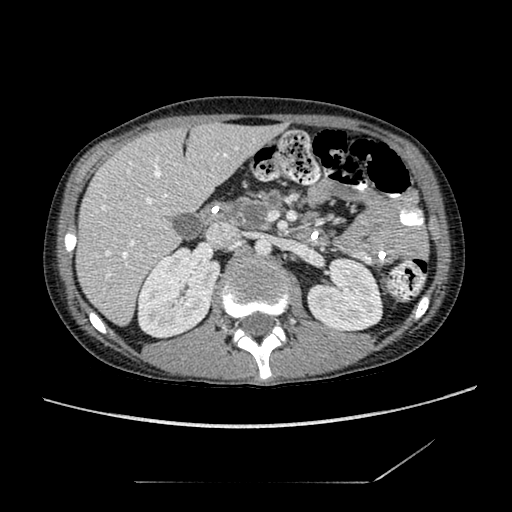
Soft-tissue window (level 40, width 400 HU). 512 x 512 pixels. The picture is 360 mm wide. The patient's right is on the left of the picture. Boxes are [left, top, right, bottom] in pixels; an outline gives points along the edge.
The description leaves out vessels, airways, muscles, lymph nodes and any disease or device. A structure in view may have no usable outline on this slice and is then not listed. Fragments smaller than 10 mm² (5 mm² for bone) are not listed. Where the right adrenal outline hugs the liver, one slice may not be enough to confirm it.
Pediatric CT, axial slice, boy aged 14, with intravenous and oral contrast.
Structures:
[{"structure": "spinal canal", "location": ["outline 254,312 262,312 272,320 271,327 267,332 260,335 255,335 245,331 242,322 245,317"]},
{"structure": "liver", "location": ["outline 210,123 287,125 216,186 196,209 173,213 169,217 168,224 180,241 148,270 139,286 129,322 117,325 91,303 76,273 79,214 88,185 97,170 132,140 161,130"]},
{"structure": "gallbladder", "location": ["outline 185,213 196,214 201,222 201,229 199,233 195,237 190,239 185,239 181,237 172,228 170,224 170,219 172,217"]},
{"structure": "pancreas", "location": ["outline 271,190 275,190 280,193 282,206 280,209 273,209 267,213 266,217 271,222 269,229 253,230 238,226 235,221 238,200 253,193"]},
{"structure": "duodenum", "location": ["outline 216,201 232,202 235,206 235,213 227,219 216,221 206,225 200,218 199,212 206,205", "outline 306,227 322,228 325,231 330,244 328,246 315,246 308,245 299,241 295,237 295,233 302,228"]},
{"structure": "small intestine", "location": ["outline 321,128 336,128 353,132 361,138 379,140 398,153 411,173 424,210 428,259 400,257 387,265 372,266 333,247 332,240 350,225 363,206 359,202 336,198 318,206 308,203 308,189 323,179 322,167 311,147 314,134"]},
{"structure": "large intestine", "location": ["outline 293,128 304,129 308,132 310,151 321,171 319,180 309,185 301,185 284,177 277,177 269,181 256,179 250,170 251,157 258,150 273,144 283,132", "outline 409,258 421,258 427,261 427,277 422,289 416,297 410,301 398,301 387,295 381,289 380,281 387,271"]},
{"structure": "right kidney", "location": ["outline 180,248 188,249 199,260 217,262 219,269 210,304 203,318 188,330 171,337 154,337 140,327 138,297 152,269 163,258"]},
{"structure": "left kidney", "location": ["outline 336,258 354,260 363,264 371,272 382,306 381,317 375,324 360,330 341,330 321,323 310,312 307,304 310,289 319,284 335,285 329,276 329,266"]},
{"structure": "skeleton", "location": ["[65, 234, 76, 250]", "[90, 313, 105, 332]", "outline 227,294 231,294 233,296 233,301 241,305 246,305 251,302 262,302 268,305 274,305 277,304 284,295 287,297 285,300 285,306 280,313 270,314 257,309 244,316 235,317 229,314 224,306 223,296", "outline 276,326 282,330 284,339 281,339 280,344 270,352 268,358 268,365 271,374 265,378 262,378 260,376 259,368 255,358 250,352 241,348 237,344 237,341 234,340 234,335 240,329 246,336 258,346 260,346 263,341 272,333 272,330", "[416, 298, 427, 317]"]},
{"structure": "outer skin contour", "location": ["outline 210,96 271,96 335,104 392,124 426,148 443,172 455,198 463,230 465,263 451,310 421,346 396,361 373,369 322,381 260,388 220,387 191,381 180,385 164,384 158,379 111,367 76,340 58,315 44,277 46,225 60,179 73,158 105,132 162,106"]}]